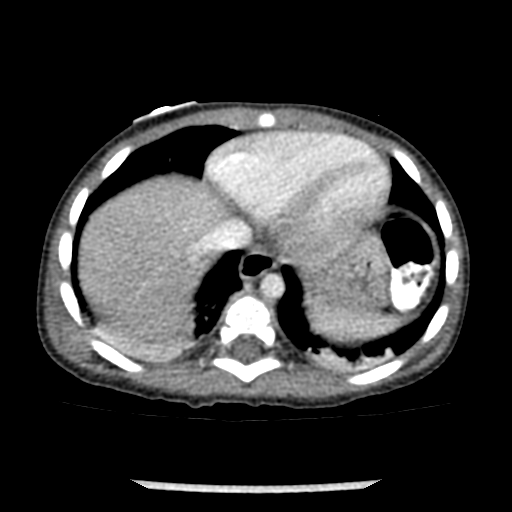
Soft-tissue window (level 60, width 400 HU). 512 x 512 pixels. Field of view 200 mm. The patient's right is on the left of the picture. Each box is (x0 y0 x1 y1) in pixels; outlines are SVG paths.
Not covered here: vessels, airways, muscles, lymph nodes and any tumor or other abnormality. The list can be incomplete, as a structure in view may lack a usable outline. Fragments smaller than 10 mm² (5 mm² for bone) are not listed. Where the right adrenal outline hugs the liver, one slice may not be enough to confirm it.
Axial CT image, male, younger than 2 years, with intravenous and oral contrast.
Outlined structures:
Vertebral canal: (233 339 261 361)
Right lung: outline M198 124L226 126L235 135L209 154L197 177L167 175L139 183L98 208L78 235L80 217L89 196L133 151L178 128Z; outline M230 251L238 252L247 266V272L242 277V285L229 298L215 325L206 331L198 332L193 309V294L212 263L222 254Z
Left lung: outline M432 305V311L428 321L419 336L405 349L401 351L397 350L393 346L391 338L395 334L416 321Z; outline M402 182L411 186H416L425 196L434 213L435 225L433 227L416 212L394 201L395 189Z
Heart: outline M277 129L331 131L370 145L384 158L388 168L389 190L383 205L369 219L322 246L297 249L279 242L217 192L206 176L208 157L220 145L246 134Z
Esophagus: (239 252 274 280)
Liver: outline M165 176H183L202 184L229 203L235 214L207 230L185 249L188 254L215 252L217 255L199 279L182 323L160 337H135L107 325L91 307L80 280V245L88 220L100 207L130 188Z; outline M356 231L360 233L358 238L343 252L327 263L317 267H306L301 265L294 257V254L296 252H310L323 248Z
Spleen: outline M310 293L338 304L377 314L399 317L403 322L396 328L370 339L359 341L334 339L319 332L311 324L305 306V298Z
Stomach: outline M367 234L377 239L385 258L386 300L380 307L375 308L330 296L317 285L320 275L329 266L344 257Z
Large bowel: outline M390 208L404 210L415 216L428 231L436 250L437 259L433 278L421 301L408 311L397 309L390 296V267L380 234V219Z
Bone: (58 232 71 268); (60 282 81 324); (69 188 88 224); (91 340 141 371); (102 147 129 177); outline M217 358L233 359L244 365H249L261 359L271 358L278 361L280 364L277 367L260 373L249 381H244L233 373L215 365L213 361Z; (220 296 274 345); (349 360 401 384); (394 150 419 182); (423 306 447 341); (436 200 452 237); (446 250 458 283)
Body surface (skin): outline M221 101L305 103L349 112L399 135L434 169L446 187L463 226L469 257V282L457 339L449 354L433 371L405 387L329 409L235 405L188 407L92 385L70 374L50 356L37 326L38 272L50 220L74 177L100 148L142 116L167 106Z